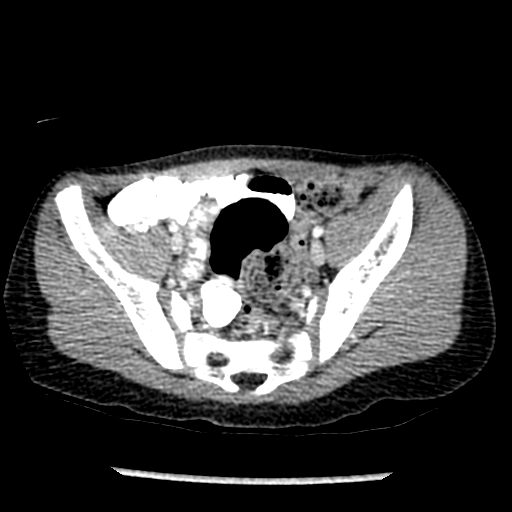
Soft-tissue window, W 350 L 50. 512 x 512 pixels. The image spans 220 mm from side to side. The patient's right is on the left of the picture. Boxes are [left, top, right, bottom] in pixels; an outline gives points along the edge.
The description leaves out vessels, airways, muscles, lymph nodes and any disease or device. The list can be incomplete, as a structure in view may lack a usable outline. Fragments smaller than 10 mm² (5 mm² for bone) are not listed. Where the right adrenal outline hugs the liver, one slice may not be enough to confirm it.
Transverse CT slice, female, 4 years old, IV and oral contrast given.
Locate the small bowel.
Outline 242,171 265,171 287,176 293,185 295,205 290,216 268,197 245,194 227,201 215,213 205,234 203,277 225,276 233,281 241,295 241,307 235,319 216,328 206,320 201,284 186,280 178,265 185,244 178,222 160,221 143,233 135,234 120,227 110,217 108,208 122,190 141,180 168,176 197,181.
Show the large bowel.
Outline 312,176 350,180 358,183 361,190 349,204 311,230 309,249 318,267 318,277 306,319 281,335 265,337 252,332 240,321 243,295 233,279 220,273 205,274 207,234 219,211 244,196 270,201 291,221 298,205 300,186.
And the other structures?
Bone: outline 70,186 79,186 87,220 98,242 111,258 129,274 158,285 156,300 174,333 183,367 167,368 156,360 140,339 115,292 73,247 55,199 58,193; outline 173,291 177,292 190,308 190,329 181,331 180,327 174,321 171,315 171,300; outline 192,332 211,333 227,342 261,340 273,342 276,345 267,358 279,365 290,364 295,359 296,346 291,341 297,334 305,332 310,341 311,357 305,361 307,369 302,375 285,381 268,392 256,393 256,389 268,377 267,373 259,371 232,373 229,379 238,388 236,391 228,391 216,383 202,380 196,376 195,368 187,365 183,348 186,333 with a hole 211,350 227,355 230,362 219,369 206,366 204,359; [307, 299, 316, 322]; outline 405,186 409,187 412,199 411,229 407,244 369,297 340,346 321,362 320,320 325,313 330,284 375,236 393,201
Body surface (skin): outline 222,144 292,145 361,154 402,153 431,165 464,206 477,232 487,265 496,330 491,352 480,371 466,384 442,397 384,402 328,425 283,429 231,428 160,419 76,399 41,385 29,372 16,344 1,302 1,283 24,223 42,190 57,175 72,168 131,162